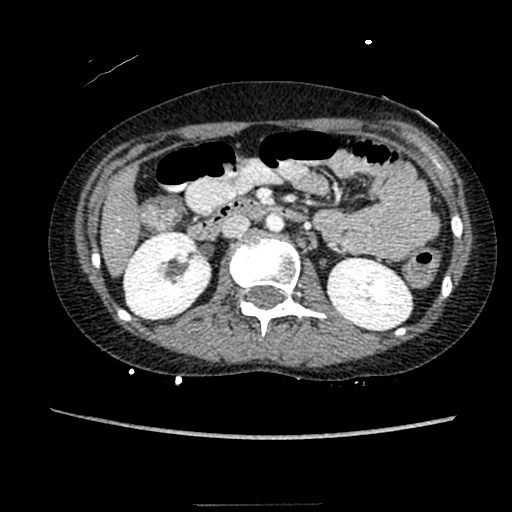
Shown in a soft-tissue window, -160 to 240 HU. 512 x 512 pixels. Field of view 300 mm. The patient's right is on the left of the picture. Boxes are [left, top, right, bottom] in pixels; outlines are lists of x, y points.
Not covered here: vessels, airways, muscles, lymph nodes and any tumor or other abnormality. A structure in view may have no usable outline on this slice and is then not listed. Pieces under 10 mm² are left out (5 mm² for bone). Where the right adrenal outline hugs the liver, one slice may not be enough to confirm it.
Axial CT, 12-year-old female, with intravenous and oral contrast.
Anatomy:
The liver is at outline 134,168 137,168 133,189 139,212 139,233 122,271 113,276 104,260 100,242 103,205 106,195 116,179; about 10.6 cm² on this slice. The right kidney is at outline 163,232 187,235 206,260 211,279 203,291 177,314 160,320 143,319 126,302 124,275 137,248 147,239; about 20.1 cm² on this slice. Large intestine: outline 172,194 175,195 182,204 182,214 176,225 166,230 151,230 146,227 142,222 140,215 142,202 146,198 151,196 164,196; outline 425,247 432,247 439,252 440,258 438,266 435,273 427,282 420,286 414,286 405,281 402,275 402,270 408,264 411,256 418,249; about 8.2 cm² on this slice. The small intestine is at outline 304,128 335,134 343,149 363,138 394,148 415,167 416,179 424,178 426,181 430,208 438,219 435,238 398,262 368,254 343,253 326,246 320,231 312,224 314,214 324,209 355,212 374,204 370,193 372,179 366,172 339,178 328,167 315,166 311,169 328,182 326,195 299,191 284,180 282,183 252,187 204,215 189,209 184,189 169,193 156,183 156,160 175,148 223,139 233,145 241,158 256,158 258,144 266,134; about 65.7 cm² on this slice. The duodenum is at outline 241,197 248,198 262,205 278,206 292,210 305,216 305,219 296,220 276,213 269,213 259,220 252,220 244,214 236,213 230,215 222,222 220,230 212,239 200,240 193,237 187,231 186,228 191,220 210,216 225,205; about 6.2 cm² on this slice. Spinal canal: outline 259,285 272,286 278,292 279,299 275,305 269,308 263,308 256,305 248,299 247,294 249,290 254,286. The left kidney is at outline 349,258 379,263 404,282 411,294 412,304 408,316 401,323 385,330 370,330 357,325 336,308 328,295 328,277 339,262; about 16.0 cm² on this slice. Skeleton: [92, 254, 99, 265]; [119, 310, 129, 319]; outline 264,240 286,242 296,252 299,260 299,272 291,291 287,292 270,284 243,287 232,276 230,263 236,251 242,246 256,246; outline 287,299 290,299 296,304 308,310 318,312 322,316 319,317 314,315 287,314 273,317 269,320 265,331 263,332 260,321 253,315 245,314 241,309 241,304 243,302 249,302 260,309 268,310; [442, 278, 451, 295]; [452, 217, 461, 234]. Outer skin contour: outline 244,80 309,82 394,100 434,122 467,159 489,203 497,240 497,263 493,284 481,312 440,355 420,367 396,375 381,377 364,373 345,381 311,381 263,371 213,377 175,377 137,369 115,359 95,345 70,318 52,280 48,230 56,197 76,161 105,132 147,108 193,90.